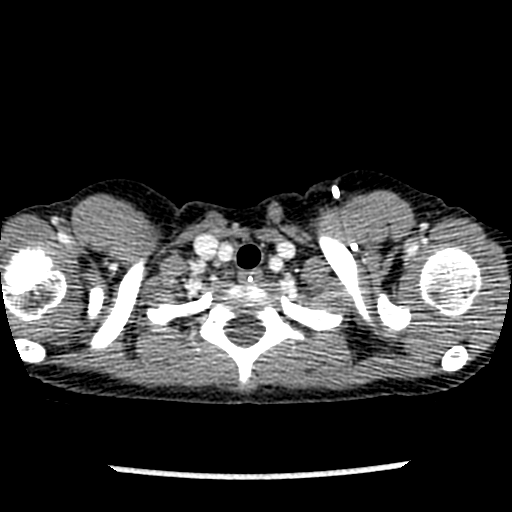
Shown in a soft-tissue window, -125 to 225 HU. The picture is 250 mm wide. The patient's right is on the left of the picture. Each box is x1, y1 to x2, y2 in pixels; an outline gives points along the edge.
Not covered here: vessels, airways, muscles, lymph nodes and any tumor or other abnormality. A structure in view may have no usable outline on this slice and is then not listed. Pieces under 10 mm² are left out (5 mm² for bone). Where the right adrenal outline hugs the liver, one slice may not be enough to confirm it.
Transverse CT slice, male, 6 years old, IV and oral contrast given.
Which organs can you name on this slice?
Spinal canal and esophagus.
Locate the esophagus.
At x1=237 y1=270 x2=262 y2=286.
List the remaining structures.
- Spinal canal: x1=226 y1=315 x2=263 y2=348
- Skeleton: outline [21, 249, 41, 250, 45, 256, 51, 259, 52, 264, 49, 270, 51, 272, 57, 270, 61, 273, 66, 283, 65, 292, 59, 302, 37, 319, 20, 319, 22, 317, 11, 312, 5, 303, 3, 291, 5, 288, 3, 286, 8, 284, 5, 280, 5, 275, 8, 272, 6, 268, 18, 261, 13, 256, 19, 255]; x1=16 y1=339 x2=44 y2=363; x1=88 y1=287 x2=103 y2=316; outline [137, 264, 140, 264, 141, 278, 135, 297, 135, 302, 127, 319, 128, 320, 123, 325, 123, 328, 118, 335, 107, 346, 95, 347, 92, 341, 95, 334, 99, 331, 111, 313, 111, 308, 115, 305, 120, 283, 129, 271]; outline [206, 292, 211, 293, 212, 299, 210, 305, 200, 311, 186, 312, 184, 314, 174, 316, 162, 324, 153, 324, 148, 317, 147, 313, 151, 308, 158, 309, 163, 304, 177, 305, 195, 301]; outline [217, 304, 227, 307, 226, 309, 233, 314, 225, 322, 222, 329, 224, 335, 238, 347, 247, 348, 252, 346, 264, 335, 266, 328, 263, 320, 258, 317, 258, 312, 267, 307, 274, 308, 282, 321, 301, 334, 303, 339, 287, 337, 280, 344, 277, 343, 271, 346, 252, 362, 249, 375, 245, 381, 242, 381, 239, 378, 239, 367, 234, 359, 225, 350, 208, 341, 200, 334, 210, 311]; x1=248 y1=287 x2=264 y2=297; outline [282, 296, 285, 296, 287, 298, 288, 297, 293, 304, 303, 308, 322, 310, 326, 313, 336, 314, 341, 318, 339, 324, 329, 329, 318, 330, 299, 322, 291, 318, 284, 312, 281, 305]; outline [322, 237, 328, 237, 336, 240, 342, 244, 352, 255, 356, 264, 356, 280, 358, 282, 357, 287, 362, 292, 360, 295, 367, 312, 367, 317, 365, 317, 360, 312, 353, 297, 348, 294, 349, 292, 346, 286, 341, 282, 338, 275, 328, 262, 320, 242]; x1=377 y1=295 x2=411 y2=329; outline [446, 248, 458, 248, 465, 252, 475, 261, 479, 269, 480, 285, 472, 306, 457, 315, 439, 312, 422, 297, 421, 286, 419, 285, 423, 267, 428, 258]; x1=442 y1=346 x2=468 y2=370
- Outer skin contour: outline [356, 170, 391, 176, 510, 235, 510, 302, 497, 339, 484, 365, 456, 387, 424, 396, 309, 404, 227, 405, 135, 400, 83, 395, 56, 388, 34, 376, 16, 356, 17, 346, 1, 304, 0, 282, 1, 220, 11, 214, 60, 200, 109, 179, 137, 181, 176, 201, 239, 207, 277, 194, 302, 190]